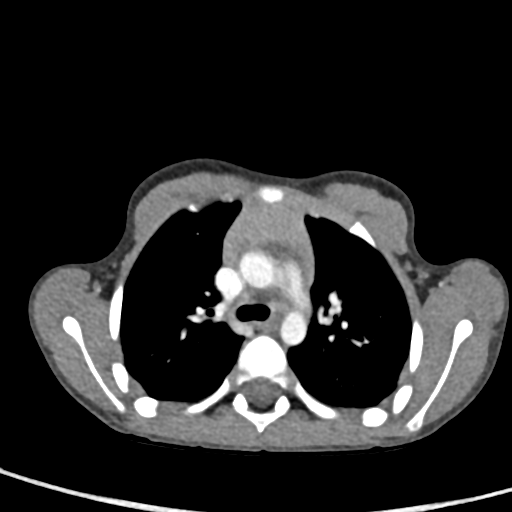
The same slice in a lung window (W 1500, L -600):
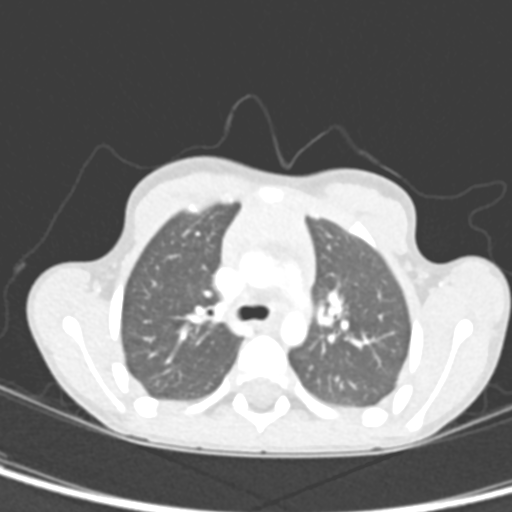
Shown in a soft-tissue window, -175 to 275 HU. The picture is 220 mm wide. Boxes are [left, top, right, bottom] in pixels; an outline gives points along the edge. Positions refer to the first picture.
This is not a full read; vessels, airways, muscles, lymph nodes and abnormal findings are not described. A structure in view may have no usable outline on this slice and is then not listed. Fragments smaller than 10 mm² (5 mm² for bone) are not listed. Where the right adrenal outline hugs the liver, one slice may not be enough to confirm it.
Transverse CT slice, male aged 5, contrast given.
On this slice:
- Right lung: outline 234,203 238,204 238,211 221,238 219,264 211,276 211,287 218,299 211,305 196,305 183,318 196,326 208,322 212,326 223,323 233,334 240,336 242,339 235,360 221,382 202,397 153,397 128,370 122,345 122,305 130,273 146,245 179,212 199,214 215,204 with a hole 186,323 190,331 179,344 177,332
- Thymus: outline 264,204 285,205 302,221 313,256 311,283 299,253 280,241 263,240 240,245 235,251 233,264 230,266 224,261 224,242 238,216 248,208
- Esophagus: [246, 324, 270, 336]
- Spinal canal: [247, 381, 276, 406]
- Left lung: outline 308,217 329,220 366,242 383,257 403,292 411,324 407,356 395,387 374,405 340,406 318,399 302,385 288,361 288,351 305,339 313,318 321,326 330,326 343,312 342,301 335,290 327,295 327,307 322,304 316,307 312,301 315,255 306,225
- Bones: outline 67,316 72,317 78,323 84,347 96,371 108,390 122,404 124,408 123,410 118,409 104,391 90,370 80,345 63,328 63,320; [109, 286, 122, 339]; [112, 363, 128, 392]; [134, 397, 157, 417]; outline 226,379 228,381 229,387 226,392 218,399 198,412 191,413 187,410 191,406 199,404 212,396 220,388; outline 238,394 241,394 244,397 247,404 247,410 255,414 272,413 275,410 276,402 281,396 284,396 286,398 289,406 283,414 267,424 260,432 258,431 257,427 253,422 235,409 233,402; [238, 336, 286, 387]; [260, 188, 282, 202]; outline 297,384 299,384 305,393 313,400 331,409 335,413 335,416 331,418 326,418 311,410 296,392 295,388; [350, 222, 374, 244]; [363, 408, 387, 426]; [393, 385, 411, 413]; outline 463,319 466,319 471,323 472,331 457,347 449,371 438,392 426,409 420,426 411,430 407,426 407,424 427,402 435,389 448,362 452,350 454,330 457,324; [409, 322, 422, 371]
- Skin surface: outline 198,158 227,161 284,176 308,176 340,170 372,174 393,184 407,198 413,213 416,242 425,256 437,262 476,259 497,270 510,285 510,325 493,369 476,396 441,427 410,445 356,454 311,456 227,454 165,447 117,431 81,405 57,379 36,341 29,316 32,291 49,271 67,264 94,260 107,253 122,233 130,200 141,183 166,166